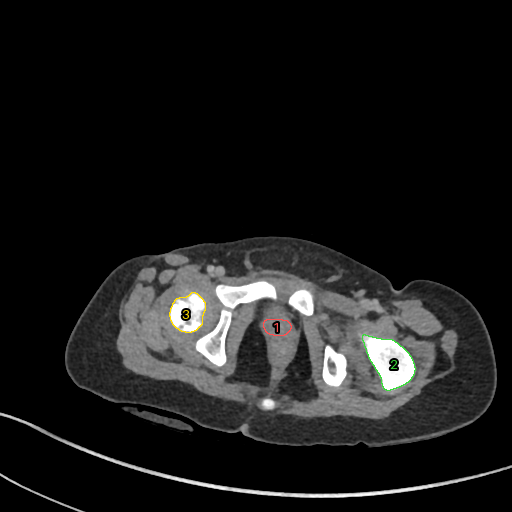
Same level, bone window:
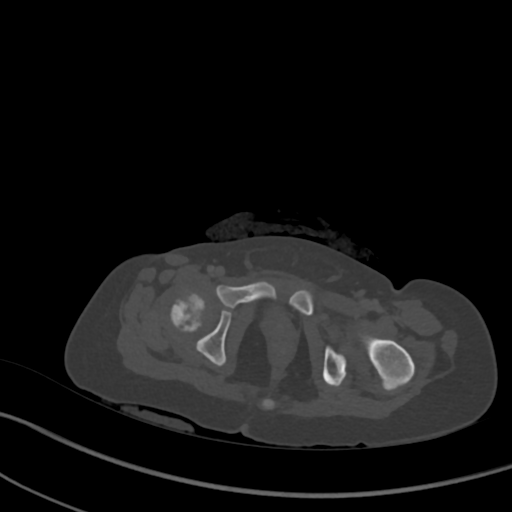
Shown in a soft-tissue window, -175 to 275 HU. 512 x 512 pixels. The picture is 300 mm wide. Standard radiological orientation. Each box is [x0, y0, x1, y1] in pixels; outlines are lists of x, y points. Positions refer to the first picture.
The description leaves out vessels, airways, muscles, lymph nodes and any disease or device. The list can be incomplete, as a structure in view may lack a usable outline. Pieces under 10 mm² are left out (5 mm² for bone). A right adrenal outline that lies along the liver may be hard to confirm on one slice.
CT, axial slice, boy, 3 years old, with contrast.
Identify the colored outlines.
1: prostate
2: left proximal femur
3: right femoral head
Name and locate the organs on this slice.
Right femoral head: outline 191,292 197,293 203,299 205,302 205,310 202,316 202,324 194,331 185,332 179,330 172,324 169,312 172,303 176,298 185,297
Prostate: outline 266,319 287,320 290,323 291,328 284,335 269,334 265,331 263,327 263,322
Rectum: outline 277,337 291,337 295,342 295,352 292,358 286,365 282,367 274,365 270,360 269,344 271,339
Left proximal femur: outline 363,334 382,339 392,339 402,346 409,353 414,363 415,370 411,379 399,387 390,390 384,389 381,383 381,378 366,352 362,340
Other bones: outline 224,310 228,310 231,316 223,343 225,361 221,365 217,365 196,348 196,343 216,327 220,320 220,316; outline 255,282 266,282 270,284 275,290 275,295 273,297 264,296 252,301 238,303 233,307 229,308 224,305 216,293 216,289 219,286 244,286; outline 299,290 304,290 308,292 311,296 313,310 309,315 301,312 294,307 290,302 290,297; outline 327,347 331,348 336,353 342,355 345,359 345,376 338,385 328,384 322,376 324,366 324,353
Skin surface: outline 275,236 334,246 382,275 396,291 410,282 427,280 447,286 463,296 483,320 495,357 495,391 483,413 460,429 410,443 291,447 204,429 194,420 164,408 138,402 114,402 82,388 71,378 65,359 70,334 97,289 121,264 138,256 191,245 216,245 246,237